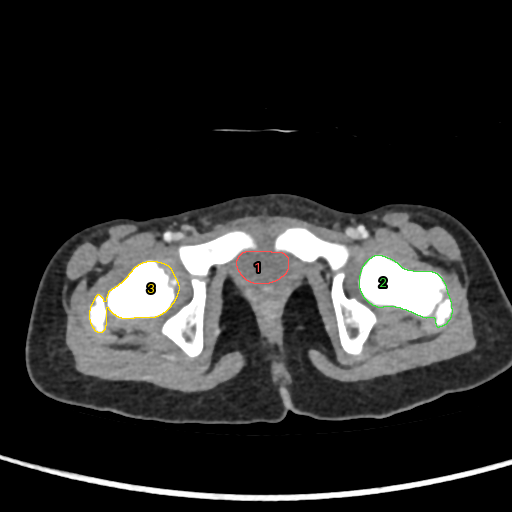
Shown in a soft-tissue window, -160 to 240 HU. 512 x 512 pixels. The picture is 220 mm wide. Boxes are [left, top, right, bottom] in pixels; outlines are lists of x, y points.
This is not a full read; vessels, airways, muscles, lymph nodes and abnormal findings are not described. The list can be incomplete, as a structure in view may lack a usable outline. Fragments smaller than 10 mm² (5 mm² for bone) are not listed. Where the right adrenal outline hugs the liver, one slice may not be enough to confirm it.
Axial CT, 2-year-old girl, with contrast.
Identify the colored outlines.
1: urinary bladder
2: left proximal femur
3: right proximal femur
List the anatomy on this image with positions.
Right proximal femur: outline 146,261 161,262 171,268 179,285 174,302 165,312 155,317 121,318 107,307 105,329 102,332 95,331 89,319 90,306 95,296 99,294 105,301 109,290 120,283 135,266
Urinary bladder: outline 245,251 282,252 288,257 288,269 283,276 275,281 269,283 250,282 240,274 236,266 236,260 238,256
Rectum: [262, 301, 273, 313]
Left proximal femur: outline 374,255 390,258 408,270 437,273 444,281 451,301 452,313 447,323 437,327 433,317 422,317 399,307 377,307 369,303 360,291 359,275 364,263
Other bones: outline 193,279 204,283 205,302 202,319 202,349 197,355 190,356 163,333 162,328 170,318 192,300 194,296 192,285; outline 231,232 244,233 251,239 253,245 243,248 230,260 224,263 212,264 204,275 196,275 189,272 180,257 180,248 204,244; outline 291,228 305,229 325,242 342,246 347,252 347,257 344,263 337,269 334,269 329,261 322,255 319,255 312,261 305,261 290,251 285,249 277,249 277,239; outline 340,273 344,276 341,284 344,296 349,300 354,299 365,306 375,316 376,320 369,330 361,350 357,354 347,352 340,341 331,295 334,278
Outer skin contour: outline 276,193 300,196 347,211 393,204 421,205 440,210 460,222 477,240 510,293 510,371 471,389 390,417 344,422 290,417 272,423 242,426 135,419 65,404 47,396 36,386 28,372 25,356 30,315 42,275 51,258 68,239 86,228 111,220 154,218 234,198